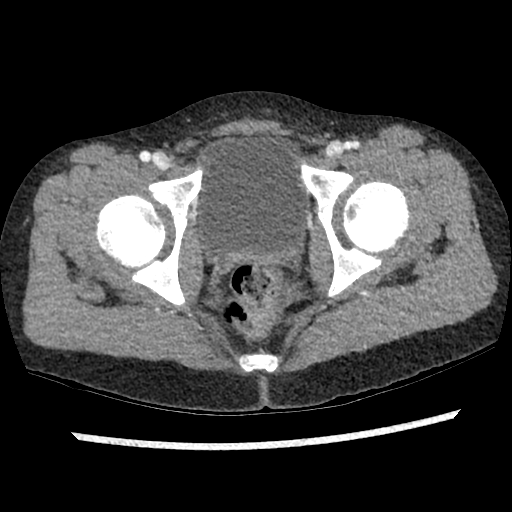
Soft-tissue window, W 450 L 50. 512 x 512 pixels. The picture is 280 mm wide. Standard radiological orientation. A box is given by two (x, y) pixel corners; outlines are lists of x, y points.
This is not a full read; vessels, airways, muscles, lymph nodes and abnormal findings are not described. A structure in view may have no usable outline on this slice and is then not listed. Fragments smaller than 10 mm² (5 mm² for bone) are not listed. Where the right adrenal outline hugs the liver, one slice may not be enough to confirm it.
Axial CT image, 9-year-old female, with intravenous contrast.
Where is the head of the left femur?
Outline (369, 182) (384, 182) (399, 188) (408, 204) (405, 231) (393, 245) (383, 251) (369, 251) (356, 245) (349, 238) (344, 226) (343, 210) (348, 198) (359, 186).
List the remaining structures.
- Head of the right femur: outline (125, 196) (137, 196) (150, 203) (164, 231) (157, 253) (147, 262) (136, 266) (119, 264) (100, 246) (97, 237) (97, 219) (102, 209) (112, 200)
- Bladder: outline (254, 136) (282, 138) (292, 142) (299, 151) (301, 174) (309, 201) (303, 245) (296, 253) (250, 254) (211, 260) (202, 245) (198, 227) (203, 180) (200, 153) (220, 140)
- Rectum: outline (250, 262) (275, 266) (283, 274) (287, 287) (286, 299) (273, 327) (260, 340) (236, 333) (222, 319) (222, 308) (228, 294) (231, 274) (237, 266)
- Remaining bones: outline (198, 169) (202, 172) (200, 189) (188, 204) (187, 222) (178, 254) (177, 275) (184, 297) (183, 303) (178, 305) (149, 287) (134, 281) (132, 276) (153, 258) (162, 262) (171, 253) (175, 241) (172, 213) (165, 204) (155, 199) (148, 188) (149, 186) (156, 182) (185, 177); outline (259, 354) (270, 355) (275, 357) (277, 359) (276, 367) (272, 371) (268, 371) (265, 368) (254, 368) (247, 371) (242, 367) (240, 363) (240, 359) (242, 357) (244, 358) (247, 356); outline (303, 164) (318, 169) (343, 172) (353, 178) (347, 187) (338, 194) (333, 204) (332, 228) (337, 240) (345, 250) (357, 248) (381, 261) (376, 268) (362, 274) (332, 296) (328, 292) (334, 273) (334, 260) (325, 229) (318, 217) (318, 202) (304, 182) (301, 168)
- Body surface (skin): outline (241, 91) (276, 92) (340, 112) (414, 120) (446, 133) (471, 152) (492, 181) (510, 220) (510, 292) (497, 335) (488, 346) (372, 391) (303, 409) (251, 412) (191, 411) (151, 405) (39, 373) (25, 363) (1, 299) (0, 239) (1, 222) (29, 171) (44, 156) (69, 142) (141, 126) (205, 98)